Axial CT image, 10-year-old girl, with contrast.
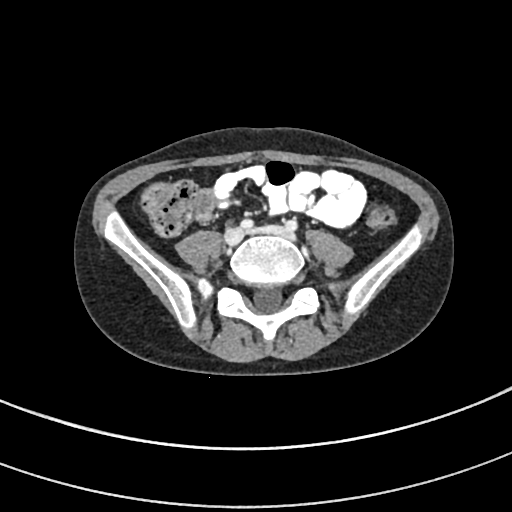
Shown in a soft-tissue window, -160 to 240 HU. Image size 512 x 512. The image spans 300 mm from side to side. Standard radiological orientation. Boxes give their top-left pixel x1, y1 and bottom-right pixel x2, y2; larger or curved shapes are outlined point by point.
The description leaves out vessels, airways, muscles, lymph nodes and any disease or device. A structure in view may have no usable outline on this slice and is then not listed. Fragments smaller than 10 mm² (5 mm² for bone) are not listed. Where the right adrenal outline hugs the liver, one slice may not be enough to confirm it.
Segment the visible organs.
| Organ or tissue | Where |
|---|---|
| Large intestine | outline [184, 179, 191, 180, 198, 187, 193, 216, 187, 226, 177, 236, 162, 238, 154, 231, 148, 215, 141, 208, 143, 190, 152, 182, 174, 183]; x1=365 y1=195 x2=397 y2=229 |
| Small intestine | outline [274, 159, 290, 162, 297, 172, 321, 173, 334, 169, 357, 179, 367, 194, 358, 219, 347, 227, 335, 228, 296, 211, 270, 216, 268, 197, 248, 178, 241, 180, 231, 192, 241, 205, 230, 205, 226, 209, 216, 207, 210, 220, 202, 222, 196, 219, 201, 188, 212, 187, 222, 174] |
| Skeleton | outline [112, 213, 115, 213, 121, 219, 129, 232, 147, 252, 179, 276, 187, 285, 195, 318, 192, 325, 188, 327, 180, 322, 162, 286, 143, 266, 106, 236, 106, 222]; x1=199 y1=280 x2=211 y2=295; outline [223, 288, 235, 290, 241, 296, 244, 305, 252, 313, 260, 316, 272, 315, 283, 311, 292, 303, 294, 295, 303, 288, 311, 288, 315, 291, 318, 305, 312, 313, 296, 315, 283, 322, 277, 328, 274, 335, 270, 339, 267, 339, 258, 327, 248, 321, 238, 317, 223, 315, 220, 312, 218, 309, 218, 293]; outline [262, 236, 283, 238, 290, 242, 300, 253, 303, 263, 292, 277, 284, 281, 249, 281, 243, 279, 234, 271, 231, 259, 237, 249, 246, 241]; outline [415, 228, 420, 234, 417, 247, 380, 282, 365, 303, 356, 311, 349, 311, 346, 304, 352, 287] |
| Outer skin contour | outline [238, 126, 256, 129, 285, 126, 328, 134, 416, 172, 437, 189, 451, 218, 453, 269, 439, 310, 416, 337, 388, 355, 332, 371, 298, 375, 214, 375, 173, 369, 141, 359, 119, 347, 92, 320, 80, 296, 74, 271, 76, 223, 90, 189, 111, 170, 173, 142] |